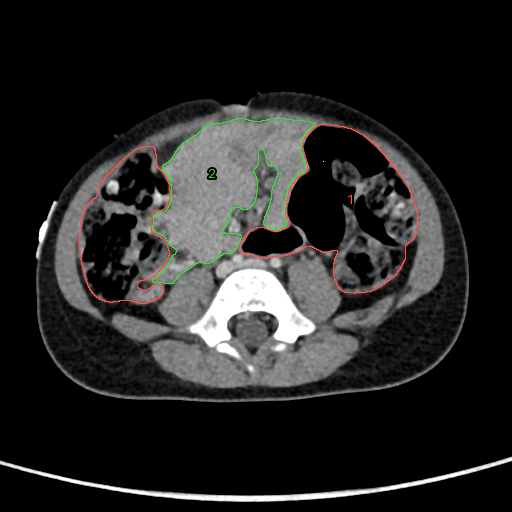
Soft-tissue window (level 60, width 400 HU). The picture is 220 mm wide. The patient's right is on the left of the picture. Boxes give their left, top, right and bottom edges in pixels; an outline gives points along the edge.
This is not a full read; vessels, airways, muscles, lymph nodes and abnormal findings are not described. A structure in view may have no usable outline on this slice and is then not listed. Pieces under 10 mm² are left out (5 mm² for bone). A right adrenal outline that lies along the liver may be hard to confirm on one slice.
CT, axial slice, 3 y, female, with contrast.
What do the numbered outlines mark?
1: large intestine
2: small intestine
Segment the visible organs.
- Large intestine: outline (143, 146) (154, 147) (156, 164) (169, 183) (167, 205) (155, 211) (151, 219) (151, 230) (165, 240) (169, 255) (154, 276) (139, 281) (137, 286) (145, 290) (161, 284) (163, 292) (146, 303) (104, 301) (91, 292) (82, 269) (79, 250) (81, 215) (88, 202) (96, 196) (105, 176) (129, 153); outline (319, 124) (351, 128) (373, 142) (404, 179) (416, 208) (416, 233) (405, 246) (405, 259) (400, 269) (371, 291) (353, 293) (339, 289) (333, 275) (336, 250) (322, 252) (306, 246) (294, 253) (267, 258) (247, 255) (239, 250) (240, 242) (251, 229) (280, 230) (289, 224) (285, 214) (288, 192) (295, 179) (307, 169) (302, 142) (306, 134)
- Small intestine: outline (236, 118) (253, 121) (285, 118) (314, 123) (300, 145) (305, 169) (290, 183) (285, 196) (283, 214) (287, 224) (276, 229) (263, 224) (278, 171) (267, 164) (264, 151) (259, 149) (258, 164) (253, 170) (257, 179) (255, 201) (247, 209) (232, 209) (222, 230) (241, 235) (235, 250) (209, 263) (196, 263) (173, 283) (153, 282) (152, 279) (176, 251) (152, 229) (154, 214) (164, 211) (171, 199) (170, 180) (162, 165) (183, 142) (208, 124)
- Bones: outline (244, 269) (260, 269) (272, 274) (295, 308) (314, 328) (308, 333) (300, 334) (291, 343) (285, 342) (274, 337) (279, 325) (275, 315) (264, 310) (240, 311) (227, 321) (230, 338) (220, 342) (232, 347) (238, 357) (219, 351) (215, 345) (210, 346) (197, 332) (191, 331) (190, 327) (201, 320) (210, 308) (225, 280) (234, 272)
- Skin surface: outline (270, 90) (309, 92) (352, 106) (399, 134) (436, 173) (457, 211) (469, 261) (467, 310) (461, 330) (449, 351) (434, 367) (400, 385) (287, 401) (216, 403) (120, 399) (96, 393) (74, 382) (50, 356) (40, 332) (36, 306) (36, 253) (67, 182) (104, 143) (155, 110) (194, 98) (234, 101)